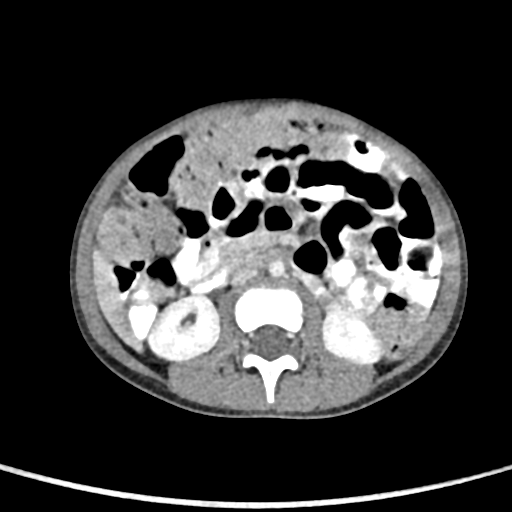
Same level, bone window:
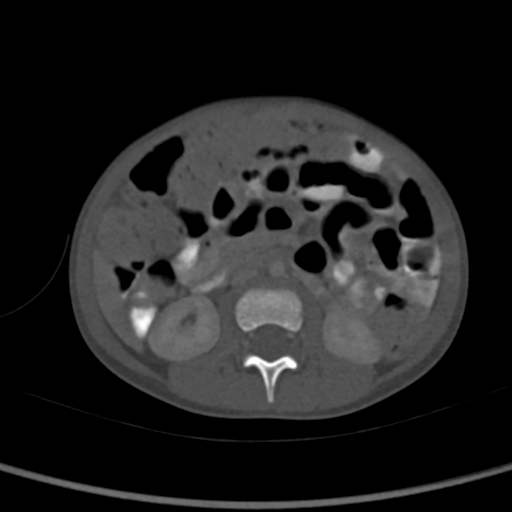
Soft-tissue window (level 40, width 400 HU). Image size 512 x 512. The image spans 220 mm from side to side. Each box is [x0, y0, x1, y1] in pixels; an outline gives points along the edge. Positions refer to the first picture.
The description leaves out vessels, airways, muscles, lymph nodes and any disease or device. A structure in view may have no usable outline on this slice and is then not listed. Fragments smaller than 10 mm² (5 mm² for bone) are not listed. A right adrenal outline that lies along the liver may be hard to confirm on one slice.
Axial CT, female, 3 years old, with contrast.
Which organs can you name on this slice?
Spinal canal, liver, duodenum, small intestine, large intestine, right kidney and left kidney.
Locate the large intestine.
Outline 260,114 339,128 348,136 347,153 339,160 305,157 248,165 219,180 200,204 180,207 176,212 179,234 166,258 177,276 181,292 162,306 141,340 116,277 96,241 98,223 104,210 127,171 162,138; outline 390,293 405,299 424,312 427,317 414,350 407,357 396,362 388,360 369,322 373,311.
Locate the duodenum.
Outline 276,247 287,248 287,255 282,259 271,261 261,268 253,268 246,264 245,261 249,256.
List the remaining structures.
Spinal canal: outline 264,324 275,324 284,330 287,335 288,345 286,351 283,354 277,357 268,358 259,355 254,350 252,345 252,332 256,328
Liver: outline 94,249 99,252 115,279 127,317 140,346 138,350 131,348 115,332 100,307 92,271 92,256
Small intestine: outline 352,133 373,142 395,158 416,178 428,198 441,247 439,284 429,313 394,291 387,292 367,317 345,307 322,305 292,271 287,258 291,250 283,244 249,254 225,285 209,293 192,293 182,284 168,258 180,236 177,213 181,208 200,206 220,181 249,166 305,158 343,161 349,153
Right kidney: outline 191,295 204,296 213,305 220,327 217,342 208,351 186,361 164,359 151,350 148,344 148,334 156,318 168,304
Left kidney: outline 330,308 339,308 351,312 368,324 381,351 381,358 378,361 372,364 357,363 338,357 325,347 323,343 323,326 326,313
Bones: outline 254,288 285,289 293,292 301,305 300,326 294,331 272,323 263,324 248,331 243,329 236,319 236,305 247,291; outline 249,355 255,355 270,361 282,356 289,356 295,361 295,367 291,369 285,369 279,374 275,382 273,396 271,398 269,398 266,394 266,389 260,372 255,367 246,365 245,359
Skin surface: outline 258,96 291,96 324,102 390,134 409,148 437,179 453,205 463,232 467,252 467,291 451,342 414,381 370,405 342,415 319,419 216,417 183,409 135,387 109,369 86,342 74,313 68,273 72,238 84,203 110,165 131,146 191,110 222,100